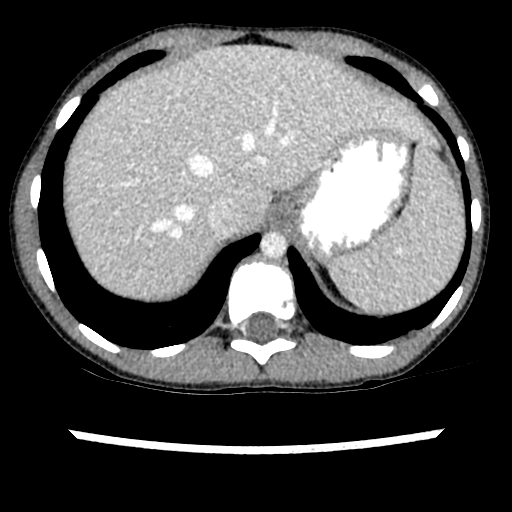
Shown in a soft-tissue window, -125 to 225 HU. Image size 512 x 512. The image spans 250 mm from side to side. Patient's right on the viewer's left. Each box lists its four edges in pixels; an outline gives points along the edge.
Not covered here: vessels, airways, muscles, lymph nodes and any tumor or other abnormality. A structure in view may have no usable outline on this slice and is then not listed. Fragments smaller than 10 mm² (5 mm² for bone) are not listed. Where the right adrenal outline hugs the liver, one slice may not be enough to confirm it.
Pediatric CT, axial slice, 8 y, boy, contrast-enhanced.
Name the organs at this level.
Right lung, liver, spinal canal, stomach, left lung and spleen.
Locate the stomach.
Outline (376, 131) (401, 135) (411, 147) (408, 183) (401, 206) (367, 243) (321, 262) (281, 216) (279, 199) (286, 191) (301, 185) (340, 142) (356, 134).
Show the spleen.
Outline (418, 144) (426, 145) (442, 160) (457, 188) (465, 223) (461, 253) (450, 278) (429, 299) (391, 313) (367, 311) (344, 295) (329, 272) (328, 262) (363, 248) (400, 216) (410, 193) (414, 151).
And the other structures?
- Right lung: outline (150, 51) (161, 54) (118, 77) (95, 94) (96, 99) (67, 144) (61, 170) (61, 215) (81, 267) (96, 286) (116, 298) (144, 306) (162, 306) (177, 302) (193, 292) (223, 250) (254, 235) (259, 240) (232, 267) (221, 306) (200, 333) (171, 345) (131, 347) (112, 341) (83, 323) (62, 300) (42, 246) (38, 205) (42, 171) (56, 135) (103, 78) (133, 56)
- Liver: outline (222, 46) (286, 48) (325, 58) (409, 106) (441, 148) (385, 130) (349, 135) (337, 142) (303, 181) (273, 191) (261, 222) (251, 230) (240, 229) (241, 208) (233, 195) (211, 200) (204, 214) (216, 243) (198, 274) (184, 288) (154, 299) (118, 293) (101, 283) (91, 272) (70, 227) (64, 180) (72, 146) (94, 108) (111, 91) (196, 52)
- Spinal canal: left=248, top=312, right=277, bottom=344
- Left lung: outline (290, 249) (298, 254) (319, 293) (330, 304) (348, 314) (375, 320) (389, 320) (394, 316) (417, 310) (434, 300) (448, 287) (460, 267) (463, 256) (466, 252) (467, 254) (459, 284) (430, 321) (420, 327) (411, 327) (384, 341) (353, 343) (323, 333) (306, 316) (296, 294) (296, 283) (288, 258); outline (353, 58) (372, 58) (374, 60) (378, 60) (386, 64) (392, 68) (407, 83) (407, 85) (417, 95) (419, 99) (416, 100) (409, 97) (371, 71) (363, 69) (351, 63) (349, 60); outline (425, 108) (436, 114) (448, 128) (458, 151) (460, 159) (459, 163) (447, 137) (434, 122) (434, 120) (425, 111); left=465, top=185, right=468, bottom=199
- Bones: left=30, top=178, right=39, bottom=205; left=37, top=251, right=53, bottom=287; left=56, top=98, right=78, bottom=126; left=80, top=325, right=117, bottom=351; left=154, top=345, right=182, bottom=357; outline (258, 262) (276, 266) (289, 277) (293, 313) (288, 318) (281, 318) (267, 311) (256, 311) (234, 323) (230, 318) (228, 307) (232, 279) (241, 266); outline (279, 338) (292, 342) (293, 346) (289, 349) (274, 352) (263, 363) (259, 362) (252, 355) (244, 351) (239, 351) (232, 346) (232, 343) (235, 340) (247, 340) (259, 345) (263, 345); left=351, top=346, right=391, bottom=357; left=419, top=85, right=437, bottom=104; outline (458, 289) (461, 290) (461, 295) (453, 309) (439, 324) (434, 325) (434, 322) (437, 317) (452, 295); left=458, top=138, right=469, bottom=158; left=471, top=201, right=481, bottom=228
- Skin surface: outline (184, 23) (253, 27) (326, 26) (356, 31) (410, 56) (427, 69) (449, 95) (467, 124) (481, 158) (489, 208) (487, 243) (477, 285) (464, 314) (448, 335) (409, 371) (391, 379) (335, 390) (242, 388) (189, 393) (157, 389) (124, 380) (84, 357) (55, 331) (29, 296) (14, 264) (9, 234) (11, 193) (28, 150) (60, 96) (90, 63) (146, 32)